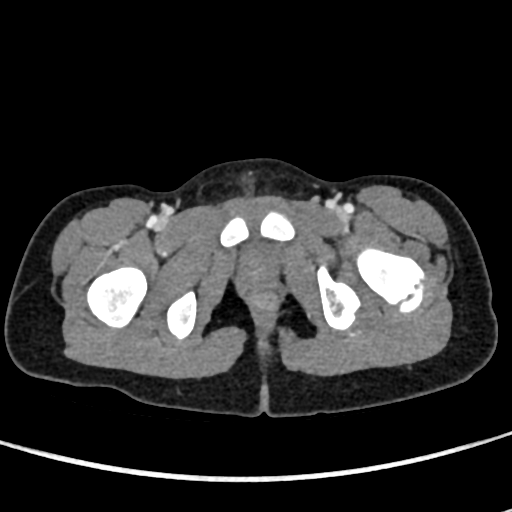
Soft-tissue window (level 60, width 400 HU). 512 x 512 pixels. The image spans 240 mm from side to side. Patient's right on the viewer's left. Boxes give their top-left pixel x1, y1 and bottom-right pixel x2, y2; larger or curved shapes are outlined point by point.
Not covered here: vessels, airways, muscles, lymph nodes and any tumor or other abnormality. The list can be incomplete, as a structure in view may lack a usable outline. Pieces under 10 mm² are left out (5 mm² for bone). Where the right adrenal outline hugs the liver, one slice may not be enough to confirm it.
Transverse CT slice, 3-year-old girl, with contrast.
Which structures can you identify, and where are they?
| Label | Position |
|---|---|
| Right proximal femur | outline [122, 267, 132, 267, 140, 270, 146, 279, 147, 292, 129, 323, 123, 327, 114, 328, 94, 315, 88, 305, 86, 294, 88, 288, 97, 277]; 6.1 cm² |
| Urinary bladder | outline [253, 240, 264, 240, 270, 242, 275, 246, 278, 252, 280, 262, 279, 270, 272, 279, 259, 282, 248, 282, 240, 279, 237, 275, 236, 255, 238, 250, 243, 243]; 3.6 cm² |
| Rectum | outline [259, 288, 273, 288, 277, 291, 279, 294, 279, 305, 276, 310, 272, 312, 259, 312, 250, 305, 248, 301, 249, 295]; 1.5 cm² |
| Left proximal femur | outline [367, 246, 376, 246, 410, 258, 420, 266, 427, 279, 427, 287, 420, 303, 414, 309, 399, 313, 362, 280, 356, 268, 356, 257]; 7.0 cm² |
| Other bones | outline [188, 292, 193, 292, 195, 297, 195, 319, 191, 331, 186, 336, 180, 339, 173, 334, 168, 327, 167, 312, 170, 306, 175, 301]; outline [237, 217, 241, 218, 244, 221, 248, 231, 248, 235, 244, 239, 233, 245, 225, 246, 222, 244, 220, 240, 221, 233, 230, 221]; outline [271, 212, 281, 215, 290, 223, 294, 231, 294, 234, 290, 239, 275, 239, 265, 236, 261, 233, 262, 221]; outline [322, 266, 326, 269, 333, 281, 337, 283, 340, 282, 348, 286, 359, 300, 360, 304, 353, 314, 354, 319, 345, 329, 334, 328, 326, 321, 317, 278, 318, 270] |
| Skin surface | outline [250, 158, 281, 160, 332, 180, 376, 174, 408, 176, 427, 182, 444, 193, 469, 224, 489, 276, 497, 339, 485, 365, 463, 385, 433, 397, 362, 413, 298, 420, 165, 409, 109, 389, 38, 379, 16, 365, 1, 339, 1, 318, 28, 242, 55, 205, 81, 190, 106, 185, 168, 189, 211, 166] |